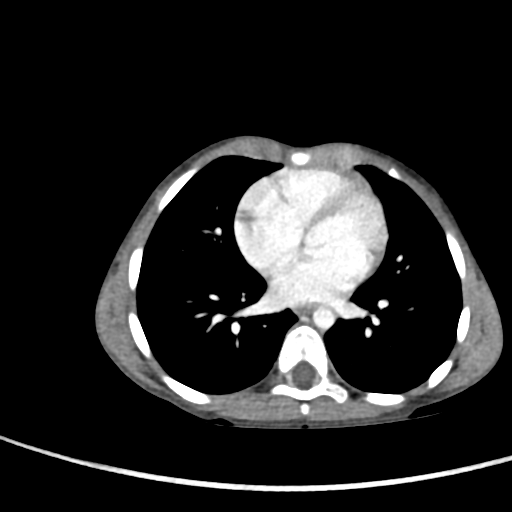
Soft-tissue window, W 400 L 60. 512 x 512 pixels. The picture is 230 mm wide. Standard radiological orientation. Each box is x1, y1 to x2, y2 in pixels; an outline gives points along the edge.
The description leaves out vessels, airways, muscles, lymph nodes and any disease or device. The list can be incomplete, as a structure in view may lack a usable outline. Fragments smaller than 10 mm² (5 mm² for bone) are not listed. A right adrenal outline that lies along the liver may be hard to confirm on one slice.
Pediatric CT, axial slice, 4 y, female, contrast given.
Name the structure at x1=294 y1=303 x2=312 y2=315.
Esophagus.
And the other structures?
Spinal canal: x1=292 y1=361 x2=316 y2=389
Right lung: outline [225, 156, 277, 166, 244, 189, 235, 204, 231, 222, 233, 239, 241, 257, 262, 278, 265, 288, 255, 301, 230, 312, 205, 309, 191, 316, 195, 320, 209, 318, 203, 331, 206, 335, 214, 326, 227, 321, 237, 350, 240, 348, 241, 319, 273, 316, 288, 310, 295, 320, 283, 334, 271, 366, 260, 379, 234, 391, 209, 393, 173, 377, 154, 354, 138, 314, 138, 281, 146, 245, 166, 207, 201, 170] with a hole [216, 225, 224, 231, 222, 244, 198, 231, 201, 227, 212, 229] with a hole [210, 291, 217, 293, 222, 300, 208, 300]; 43.5 cm²
Left lung: outline [365, 166, 400, 182, 423, 203, 443, 233, 461, 293, 455, 338, 449, 352, 420, 383, 396, 393, 369, 391, 347, 381, 336, 368, 325, 339, 326, 333, 339, 321, 366, 319, 368, 324, 363, 327, 363, 336, 369, 340, 374, 329, 382, 324, 379, 313, 390, 305, 386, 297, 381, 297, 375, 302, 375, 309, 371, 310, 353, 299, 355, 293, 379, 270, 390, 241, 384, 202, 361, 171]; 33.2 cm²
Heart: outline [294, 166, 328, 167, 345, 172, 363, 184, 381, 207, 387, 232, 385, 249, 375, 270, 356, 284, 346, 297, 332, 301, 291, 301, 274, 295, 268, 290, 266, 278, 245, 258, 236, 240, 235, 215, 244, 193, 259, 180]; 32.9 cm²
Bones: x1=128 y1=248 x2=141 y2=289; x1=129 y1=313 x2=149 y2=356; outline [193, 169, 195, 171, 192, 175, 173, 197, 161, 209, 159, 209, 160, 200, 170, 186, 178, 178]; outline [165, 376, 205, 395, 209, 401, 206, 403, 195, 403, 185, 399, 175, 392, 166, 383, 164, 380]; outline [300, 326, 308, 326, 318, 334, 327, 360, 326, 377, 331, 384, 345, 391, 346, 397, 342, 402, 338, 402, 330, 395, 325, 394, 311, 399, 298, 399, 289, 395, 272, 392, 276, 386, 281, 384, 299, 390, 308, 390, 317, 385, 322, 379, 316, 368, 303, 358, 286, 372, 283, 372, 279, 367, 280, 353, 288, 334]; x1=292 y1=153 x2=309 y2=164; x1=366 y1=393 x2=403 y2=405; x1=429 y1=360 x2=451 y2=387; x1=447 y1=233 x2=465 y2=278; x1=457 y1=307 x2=469 y2=341
Skin surface: outline [245, 136, 302, 146, 329, 142, 360, 144, 399, 160, 423, 177, 447, 205, 495, 300, 502, 343, 490, 370, 463, 391, 396, 421, 309, 429, 242, 427, 201, 419, 131, 380, 110, 358, 96, 329, 96, 303, 108, 268, 147, 200, 173, 171, 218, 143]